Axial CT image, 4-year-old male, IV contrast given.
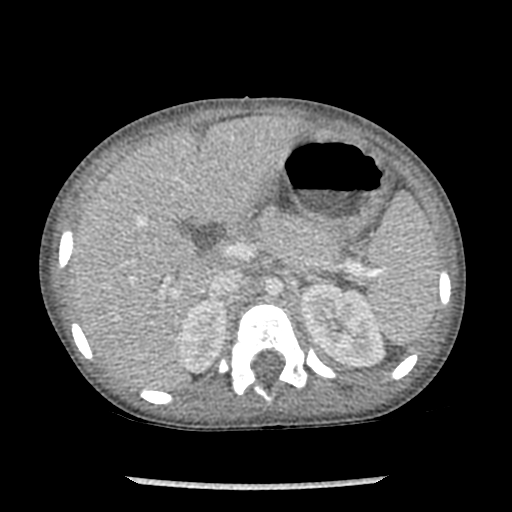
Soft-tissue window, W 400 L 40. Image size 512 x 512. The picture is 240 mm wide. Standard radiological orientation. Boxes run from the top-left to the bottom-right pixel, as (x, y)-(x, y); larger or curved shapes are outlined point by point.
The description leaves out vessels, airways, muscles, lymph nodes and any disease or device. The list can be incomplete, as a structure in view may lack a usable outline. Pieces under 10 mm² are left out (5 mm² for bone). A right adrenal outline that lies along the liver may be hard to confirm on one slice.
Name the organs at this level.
Spinal canal, liver, gallbladder, spleen, stomach, pancreas, right kidney and left kidney.
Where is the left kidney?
Outline (317, 285) (331, 285) (345, 292) (357, 290) (362, 293) (383, 342) (384, 354) (380, 360) (369, 365) (353, 365) (336, 359) (320, 345) (308, 327) (303, 309) (305, 291).
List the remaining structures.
Spinal canal: (250, 348)-(285, 382)
Liver: outline (266, 116) (304, 117) (316, 126) (297, 134) (288, 143) (247, 218) (231, 220) (208, 213) (186, 212) (172, 222) (175, 235) (200, 257) (209, 260) (212, 266) (207, 290) (183, 312) (175, 333) (176, 356) (189, 375) (191, 385) (185, 389) (162, 390) (116, 379) (100, 366) (92, 351) (74, 276) (76, 239) (88, 202) (121, 162) (158, 140) (205, 125)
Gallbladder: (176, 217)-(227, 252)
Spleen: outline (401, 189) (416, 201) (433, 227) (438, 285) (433, 312) (426, 327) (415, 340) (400, 346) (383, 331) (370, 298) (369, 287) (383, 269) (368, 258) (368, 252) (388, 205)
Stomach: outline (308, 136) (335, 136) (351, 140) (379, 156) (391, 171) (392, 184) (385, 202) (352, 240) (307, 215) (290, 213) (263, 203) (263, 194) (291, 146)
Pancreas: outline (263, 210) (303, 218) (328, 231) (339, 240) (341, 246) (339, 258) (326, 264) (300, 264) (274, 255) (263, 244) (258, 229) (259, 215)
Right kidney: outline (205, 301) (218, 301) (223, 305) (225, 310) (225, 332) (220, 350) (212, 364) (205, 370) (194, 373) (183, 363) (179, 353) (178, 342) (186, 316) (194, 306)
Skeleton: (59, 231)-(73, 266); (72, 324)-(92, 358); (141, 390)-(171, 404); (219, 360)-(227, 372); outline (261, 304) (276, 306) (287, 316) (304, 355) (302, 369) (306, 378) (300, 387) (281, 380) (280, 375) (286, 364) (285, 357) (274, 347) (266, 347) (255, 353) (251, 359) (249, 365) (254, 380) (239, 394) (233, 386) (232, 350) (238, 341) (237, 333) (242, 316) (254, 306); outline (256, 387) (263, 390) (267, 396) (270, 396) (272, 392) (275, 394) (269, 405) (266, 404) (267, 402) (265, 397) (257, 392) (255, 389); (306, 349)-(334, 377); (392, 355)-(416, 379); (439, 272)-(450, 303)
Outer skin contour: outline (245, 97) (320, 102) (373, 122) (405, 144) (427, 166) (451, 204) (465, 261) (465, 298) (455, 341) (432, 380) (408, 402) (378, 419) (327, 427) (243, 431) (192, 431) (153, 425) (121, 410) (89, 383) (73, 362) (48, 316) (39, 276) (42, 233) (58, 192) (84, 157) (118, 129) (152, 112) (196, 100)